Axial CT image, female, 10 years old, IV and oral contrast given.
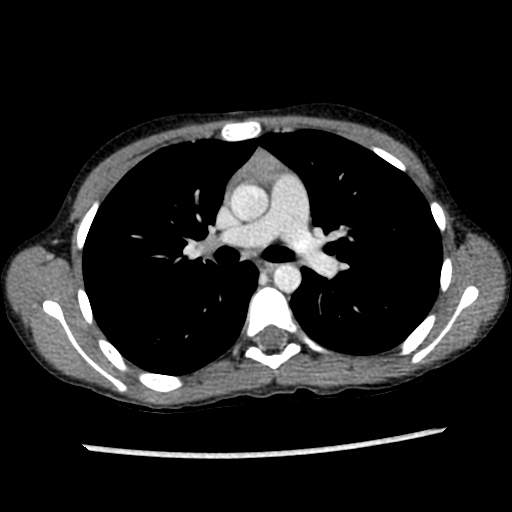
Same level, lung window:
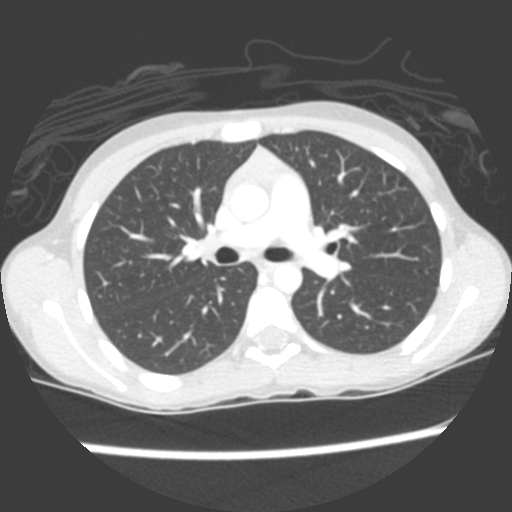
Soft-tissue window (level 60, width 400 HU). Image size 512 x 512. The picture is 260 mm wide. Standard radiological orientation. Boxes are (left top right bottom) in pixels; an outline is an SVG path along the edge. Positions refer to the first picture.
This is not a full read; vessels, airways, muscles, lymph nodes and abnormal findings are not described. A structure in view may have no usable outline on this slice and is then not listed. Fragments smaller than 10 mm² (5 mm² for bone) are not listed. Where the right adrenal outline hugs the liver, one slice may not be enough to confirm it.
Structures:
Right lung: outline M268 134L275 136V150L272 152L261 145L253 150L225 183L215 219L207 224L205 236L195 239L184 235L181 253L171 263L176 264L184 258L216 264V251L226 246L237 253L238 262L247 261L256 268L257 284L249 297L239 333L222 353L192 371L170 375L141 367L123 355L102 330L86 292L84 245L100 206L133 168L162 148L186 142L194 144L200 140L244 142Z with a hole M197 187L200 189L201 224L195 219L192 195Z. Thymus at outline M258 147L263 148L281 162L284 165V168L267 171L239 179H232L233 175L254 154Z. Spinal canal: outline M270 325L279 328L285 335V340L283 345L279 348L263 349L257 340L258 333Z. The left lung is at outline M300 130H319L344 138L401 171L425 199L439 232L441 267L435 299L407 336L383 351L358 354L328 347L303 329L290 305L292 295L302 283L303 268L328 280L350 268L335 253L325 251L327 244L341 238L355 241L350 233L353 228L345 223L327 232L314 224L310 197L302 178L257 142L267 134H288Z. Esophagus: (257 260 274 275). Skeleton: outline M47 300L55 302L60 307L63 318L81 350L107 374L121 382L125 387L123 390H120L109 379L93 367L77 350L69 339L61 322L44 310L43 304Z; (77 204 97 246); (78 291 91 321); (100 340 124 369); outline M145 374H160L165 376H171L177 380L179 385L176 388L168 391H157L148 387L142 382L141 377Z; outline M245 122H256L259 125V130L254 136L243 139H227L223 136L222 131L227 124H239Z; outline M289 344H295L299 347V350L274 368L249 357L246 354L247 351L253 347L257 348L266 356L278 355L282 353Z; outline M263 288H273L283 296L290 314L291 322L295 326L293 331L269 323L253 335L248 334L250 306L254 296Z; (306 339 319 349); (375 148 403 169); outline M430 316L433 317V324L425 337L414 349L408 353H405L404 344L408 337L420 324Z; outline M469 286H473L477 289L478 293L476 298L458 313L448 330L437 343L421 359L415 362L413 361L414 356L431 344L444 330L454 316L464 291Z; (432 204 445 228); (440 260 451 289). The outer skin contour is at outline M317 102L363 110L410 135L429 156L461 209L510 256V299L496 323L475 347L451 363L392 389L347 391L332 396L295 392L267 398H236L204 407L176 410H153L106 399L54 377L35 360L16 334L1 300V264L20 244L51 221L78 172L101 146L121 132L161 116L269 109Z.